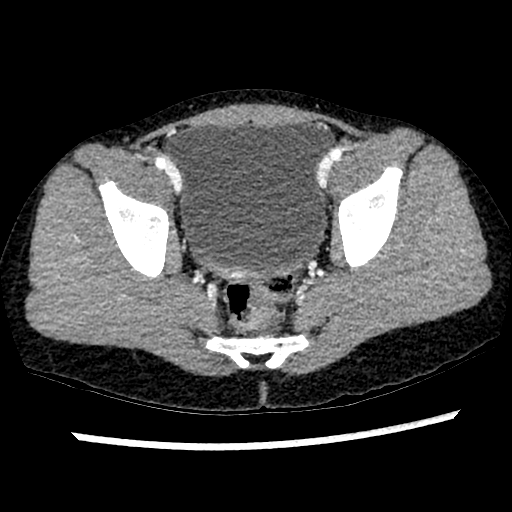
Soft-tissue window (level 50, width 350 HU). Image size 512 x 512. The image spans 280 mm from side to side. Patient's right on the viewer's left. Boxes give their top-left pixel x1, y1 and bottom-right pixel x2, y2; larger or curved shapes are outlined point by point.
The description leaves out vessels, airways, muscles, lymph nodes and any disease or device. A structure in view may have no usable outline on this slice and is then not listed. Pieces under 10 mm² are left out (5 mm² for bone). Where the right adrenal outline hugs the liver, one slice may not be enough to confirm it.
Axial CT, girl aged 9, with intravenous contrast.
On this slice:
| Structure | Location |
|---|---|
| Large intestine | x1=256 y1=272 x2=298 y2=304 |
| Urinary bladder | outline [310, 120, 323, 122, 334, 139, 334, 145, 323, 153, 315, 173, 325, 203, 325, 215, 312, 256, 287, 269, 261, 272, 223, 268, 198, 255, 182, 225, 180, 195, 183, 175, 165, 152, 167, 138, 197, 126, 281, 127] |
| Rectum | x1=224 y1=280 x2=283 y2=333 |
| Skeleton | outline [108, 181, 112, 181, 124, 195, 157, 206, 167, 215, 168, 235, 164, 264, 154, 277, 134, 269, 117, 244, 99, 189, 100, 185]; outline [300, 335, 306, 339, 308, 344, 301, 350, 291, 352, 277, 367, 274, 368, 266, 365, 266, 362, 274, 353, 272, 351, 258, 354, 242, 351, 240, 355, 248, 362, 248, 365, 246, 367, 240, 367, 227, 354, 206, 347, 207, 342, 214, 337, 225, 340, 255, 339, 260, 337, 264, 339, 277, 339]; outline [387, 167, 396, 167, 402, 172, 398, 184, 396, 213, 390, 232, 373, 257, 364, 264, 351, 266, 346, 261, 343, 250, 338, 219, 339, 206, 344, 199, 378, 180] |
| Outer skin contour | outline [250, 88, 296, 92, 409, 123, 447, 146, 475, 173, 510, 226, 510, 292, 494, 337, 470, 354, 398, 385, 314, 407, 245, 412, 202, 412, 163, 407, 121, 397, 30, 367, 18, 349, 1, 299, 0, 255, 1, 246, 35, 186, 62, 156, 91, 136, 135, 122, 195, 96] |